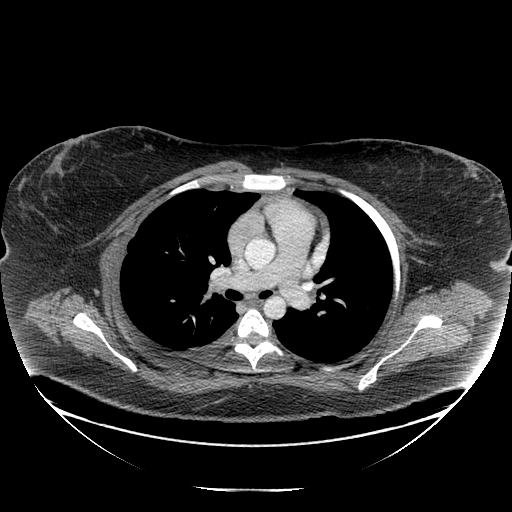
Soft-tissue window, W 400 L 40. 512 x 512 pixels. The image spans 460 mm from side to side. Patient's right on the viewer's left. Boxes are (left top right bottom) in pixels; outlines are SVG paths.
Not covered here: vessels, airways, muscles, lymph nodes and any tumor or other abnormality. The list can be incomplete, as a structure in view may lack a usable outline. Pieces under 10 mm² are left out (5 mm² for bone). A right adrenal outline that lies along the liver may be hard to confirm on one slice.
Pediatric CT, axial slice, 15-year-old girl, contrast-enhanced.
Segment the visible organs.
| Organ or tissue | Where |
|---|---|
| Right breast | outline M129 125L145 126L213 146L224 158L156 185L80 243L38 250L11 249L4 245L2 217L5 196L19 170L59 142L97 130Z; 128.1 cm² |
| Right lung | outline M190 190L250 192L258 197L228 228L226 244L230 262L217 265V261L208 256L214 268L200 303L209 300L213 294L225 298L228 290H235L241 295L239 299L232 300L237 314L235 321L209 343L175 349L151 339L130 318L121 296V269L128 253L127 246L144 220L166 201Z with a hole M191 314L196 318L195 324L190 317Z; 115.8 cm² |
| Heart | outline M267 195L301 198L318 208L328 221V248L318 269L289 287L242 285L235 274L228 247L233 222Z; 61.9 cm² |
| Spinal canal | (246 332 260 344) |
| Left lung | outline M299 192H325L355 204L381 234L390 258L391 293L379 327L359 350L336 361H315L291 351L283 345L273 325L291 308L305 312L318 301L325 300L327 295L323 288L336 279L334 275L320 282L315 279L327 258L331 223L320 206L301 197Z with a hole M333 297L343 299L347 306L345 308L335 302Z with a hole M319 309L327 311L319 318L316 315Z; 88.7 cm² |
| Left breast | outline M365 138L442 148L491 170L498 177L506 200L511 229L508 259L491 271L459 267L436 252L373 193L339 175L309 165L302 156L304 150L313 144Z; 122.4 cm² |
| Bones | outline M79 313L85 314L100 329L105 340L111 348L131 361L136 368L135 371L118 356L115 355L106 343L96 333L93 331L80 328L73 322L75 316Z; (172 181 197 193); outline M265 341L269 342L276 347L281 352V354L276 350L265 353L256 362L255 369L253 368L248 358L236 351L235 349V346L239 343H245L251 348H254Z; (238 309 268 337); (243 175 285 189); outline M342 191L353 194L369 204L388 225L396 242L398 251L399 282L397 290L395 265L393 262V257L389 245L385 237L372 218L357 203L344 194Z; outline M399 348L401 349L387 357L378 366L376 370V378L372 382L360 389L358 386L362 378L383 358L390 355Z; outline M426 315H434L440 318L442 320L440 327L421 328L403 346L413 334L415 330L414 329L421 318Z |
| Skin surface | outline M114 126H146L211 144L298 146L353 138H386L455 151L485 166L500 182L511 224V255L508 261L511 264V288L498 339L486 366L463 393H445L391 413L357 419L321 417L274 423H214L149 417L107 405L55 381L34 377L18 350L2 296L1 221L5 192L10 180L42 151L65 140Z; outline M441 408H445V412L435 421H429L430 416Z |